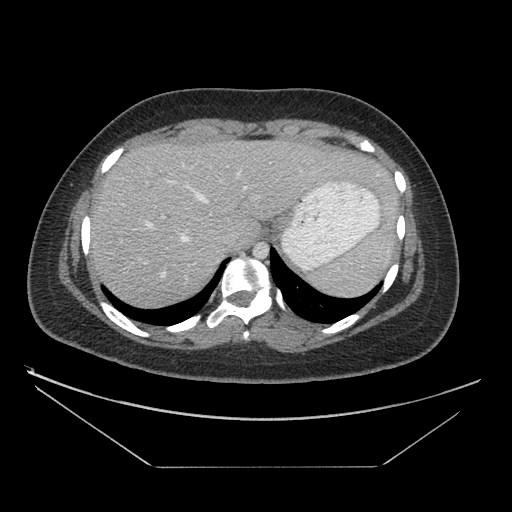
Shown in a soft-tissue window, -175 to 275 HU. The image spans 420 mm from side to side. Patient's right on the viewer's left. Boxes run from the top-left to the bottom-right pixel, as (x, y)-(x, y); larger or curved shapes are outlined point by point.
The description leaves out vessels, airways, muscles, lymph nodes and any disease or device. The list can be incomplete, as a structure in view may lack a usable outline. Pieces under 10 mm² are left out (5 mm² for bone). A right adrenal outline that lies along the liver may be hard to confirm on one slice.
Axial CT image, female, 13 years old, with intravenous and oral contrast.
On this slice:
- Liver: outline (234, 140) (293, 141) (375, 160) (390, 172) (395, 182) (398, 213) (394, 232) (381, 226) (383, 207) (376, 191) (359, 181) (335, 176) (314, 183) (297, 197) (288, 210) (261, 219) (260, 233) (254, 243) (226, 256) (193, 295) (153, 308) (131, 305) (122, 300) (100, 279) (91, 250) (92, 211) (113, 165) (129, 150) (147, 144); 196.6 cm²
- Right lung: outline (219, 270) (221, 271) (219, 280) (201, 307) (186, 319) (170, 325) (158, 325) (134, 319) (118, 309) (107, 295) (109, 293) (124, 304) (141, 310) (157, 310) (160, 308) (166, 308) (194, 297) (206, 287); 11.0 cm²
- Spinal canal: (230, 291)-(253, 305)
- Left lung: outline (272, 250) (294, 274) (321, 294) (332, 298) (346, 299) (358, 298) (374, 290) (375, 294) (356, 311) (336, 321) (321, 323) (306, 319) (297, 314) (286, 302) (282, 291) (274, 281) (270, 268) (270, 253); 18.3 cm²
- Stomach: outline (335, 178) (349, 180) (372, 191) (380, 202) (380, 223) (351, 249) (303, 273) (285, 256) (272, 230) (272, 222) (288, 212) (312, 187); 45.9 cm²
- Spleen: outline (377, 230) (383, 230) (390, 235) (393, 250) (382, 275) (366, 290) (353, 295) (333, 294) (317, 287) (304, 277) (345, 254); 21.6 cm²
- Bones: (81, 217)-(90, 253); outline (119, 149) (122, 150) (119, 157) (107, 170) (103, 172) (101, 169) (102, 164) (106, 158) (111, 153); outline (104, 303) (118, 311) (139, 330) (147, 333) (147, 335) (142, 336) (132, 333) (112, 321) (106, 315) (103, 309) (102, 304); outline (194, 316) (199, 317) (192, 327) (179, 332) (172, 332) (168, 329) (170, 326) (179, 324); outline (251, 259) (260, 262) (267, 271) (267, 278) (269, 282) (268, 295) (271, 299) (269, 308) (264, 312) (250, 318) (247, 323) (245, 323) (240, 317) (236, 315) (228, 314) (216, 325) (211, 328) (209, 327) (207, 324) (209, 316) (218, 308) (222, 302) (226, 301) (237, 307) (246, 308) (250, 305) (251, 301) (258, 291) (263, 287) (257, 282) (258, 277) (255, 273) (256, 270) (249, 263); (221, 259)-(251, 296); (276, 291)-(283, 307); outline (352, 315) (356, 315) (358, 317) (353, 323) (347, 327) (332, 333) (325, 333) (323, 331) (324, 329) (329, 328) (335, 323); (360, 140)-(373, 151); outline (394, 264) (397, 265) (396, 275) (390, 286) (386, 290) (384, 290) (384, 281) (386, 275) (389, 269); (394, 171)-(405, 191); (396, 216)-(405, 239)
- Skin surface: outline (188, 88) (330, 90) (370, 104) (406, 133) (429, 165) (439, 186) (451, 221) (459, 262) (455, 311) (446, 332) (430, 351) (402, 367) (362, 377) (296, 385) (235, 385) (171, 379) (124, 367) (60, 343) (41, 329) (30, 309) (26, 279) (36, 228) (56, 184) (79, 152) (119, 114) (152, 96)